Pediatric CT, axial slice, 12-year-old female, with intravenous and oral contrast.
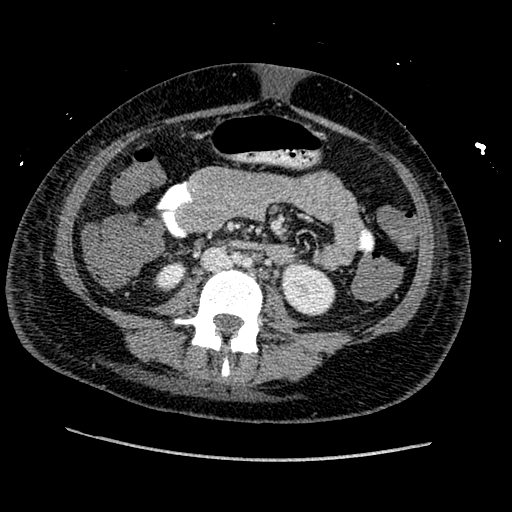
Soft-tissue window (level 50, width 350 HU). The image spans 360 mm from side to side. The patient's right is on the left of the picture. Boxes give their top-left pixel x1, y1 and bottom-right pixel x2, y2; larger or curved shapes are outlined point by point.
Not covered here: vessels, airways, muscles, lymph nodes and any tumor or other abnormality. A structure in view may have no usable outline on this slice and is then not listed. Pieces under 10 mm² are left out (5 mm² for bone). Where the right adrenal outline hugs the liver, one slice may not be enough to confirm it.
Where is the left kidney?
At x1=283 y1=265 x2=334 y2=314; about 10.0 cm² on this slice.
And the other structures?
Large intestine: outline [140, 147, 150, 147, 157, 153, 164, 176, 163, 187, 151, 204, 162, 225, 163, 246, 159, 255, 142, 267, 131, 285, 112, 288, 101, 284, 88, 268, 81, 229, 120, 211, 110, 197, 109, 181, 130, 153]; x1=350 y1=254 x2=404 y2=300; x1=378 y1=202 x2=419 y2=253; about 53.9 cm² on this slice
Small intestine: outline [207, 166, 288, 177, 319, 169, 332, 170, 353, 193, 361, 219, 374, 236, 374, 247, 364, 253, 358, 251, 347, 267, 332, 270, 321, 267, 314, 258, 314, 251, 321, 244, 333, 241, 332, 226, 285, 201, 272, 202, 262, 221, 234, 216, 217, 230, 174, 237, 158, 214, 156, 204, 166, 189, 185, 182, 198, 169]; outline [232, 241, 286, 245, 293, 249, 294, 260, 291, 263, 278, 264, 267, 252, 255, 249, 236, 248, 232, 246]; about 58.9 cm² on this slice
Right kidney: x1=156 y1=262 x2=184 y2=289; about 2.9 cm² on this slice
Stomach: outline [252, 114, 284, 116, 310, 127, 324, 144, 319, 162, 308, 169, 294, 170, 239, 163, 219, 156, 212, 145, 214, 128, 227, 119]; about 25.0 cm² on this slice
Skeleton: outline [230, 270, 252, 278, 261, 293, 261, 304, 257, 314, 258, 331, 255, 337, 257, 351, 248, 353, 232, 350, 231, 340, 238, 335, 244, 322, 237, 315, 218, 313, 212, 318, 216, 328, 215, 334, 219, 336, 221, 342, 216, 350, 192, 343, 196, 332, 193, 324, 176, 322, 178, 319, 188, 320, 195, 317, 206, 283, 219, 272]; x1=222 y1=360 x2=229 y2=375
Outer skin contour: outline [234, 62, 259, 62, 310, 70, 362, 92, 410, 132, 455, 200, 471, 256, 471, 283, 465, 313, 435, 375, 412, 396, 392, 407, 362, 417, 305, 425, 213, 421, 153, 411, 54, 371, 26, 350, 14, 330, 4, 296, 10, 250, 24, 211, 52, 166, 97, 122, 147, 88, 185, 72]